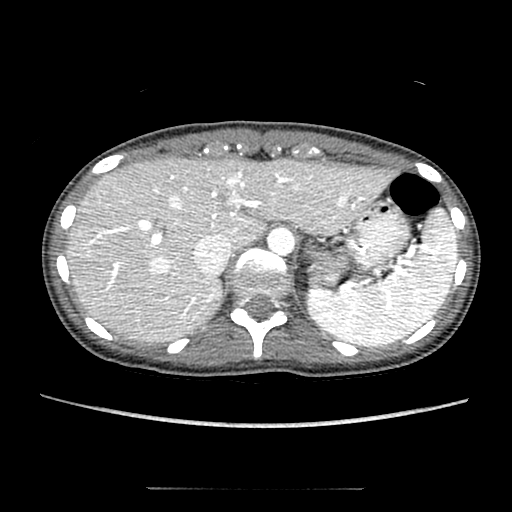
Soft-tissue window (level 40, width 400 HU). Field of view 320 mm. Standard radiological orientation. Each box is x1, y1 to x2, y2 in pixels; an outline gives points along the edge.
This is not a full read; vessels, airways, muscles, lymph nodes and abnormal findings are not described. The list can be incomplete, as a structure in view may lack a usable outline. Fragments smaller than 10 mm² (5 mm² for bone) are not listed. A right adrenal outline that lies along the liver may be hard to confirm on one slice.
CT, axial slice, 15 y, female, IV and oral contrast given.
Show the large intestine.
Outline [404, 172, 412, 172, 424, 177, 438, 189, 441, 195, 441, 200, 429, 207, 414, 223, 388, 191, 389, 186].
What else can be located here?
Liver: outline [168, 157, 246, 161, 287, 158, 399, 171, 354, 218, 331, 234, 318, 235, 284, 221, 270, 221, 263, 233, 241, 247, 229, 260, 221, 277, 222, 299, 211, 319, 178, 339, 158, 343, 134, 342, 113, 334, 86, 312, 72, 285, 66, 242, 84, 196, 98, 179, 128, 164]
Spinal canal: x1=247 y1=293 x2=273 y2=317
Stomach: outline [378, 199, 395, 206, 411, 228, 409, 242, 394, 259, 370, 275, 356, 279, 338, 265, 314, 263, 302, 257, 302, 248, 308, 237, 324, 242, 341, 232]
Spleen: outline [433, 207, 442, 207, 447, 212, 457, 243, 457, 258, 449, 290, 439, 309, 427, 322, 395, 341, 364, 346, 328, 333, 310, 317, 306, 309, 309, 288, 343, 293, 380, 284, 392, 272, 404, 268, 422, 245, 421, 228]
Left kidney: x1=308 y1=267 x2=341 y2=287
Bones: x1=56 y1=256 x2=68 y2=281; x1=60 y1=206 x2=75 y2=227; x1=86 y1=318 x2=111 y2=339; x1=93 y1=156 x2=120 y2=173; x1=168 y1=338 x2=187 y2=353; outline [237, 308, 244, 310, 253, 320, 257, 322, 263, 322, 269, 319, 277, 312, 283, 313, 286, 318, 283, 323, 270, 328, 266, 332, 261, 345, 261, 354, 257, 357, 254, 355, 254, 343, 250, 333, 245, 327, 235, 322, 231, 317, 232, 312]; x1=236 y1=248 x2=285 y2=272; x1=333 y1=341 x2=356 y2=355; outline [429, 321, 433, 321, 434, 324, 432, 328, 424, 336, 411, 343, 408, 343, 406, 341, 412, 334]; x1=418 y1=164 x2=440 y2=181; x1=451 y1=208 x2=464 y2=228; x1=454 y1=260 x2=465 y2=284
Skin surface: outline [229, 120, 303, 122, 361, 132, 417, 152, 451, 179, 473, 216, 479, 238, 480, 266, 475, 292, 465, 316, 438, 349, 418, 361, 376, 374, 305, 377, 273, 372, 189, 377, 105, 361, 85, 349, 70, 334, 52, 305, 42, 269, 44, 229, 64, 188, 94, 158, 136, 136, 181, 124]